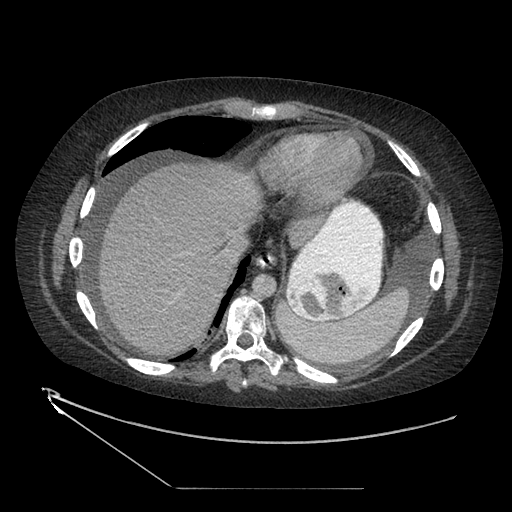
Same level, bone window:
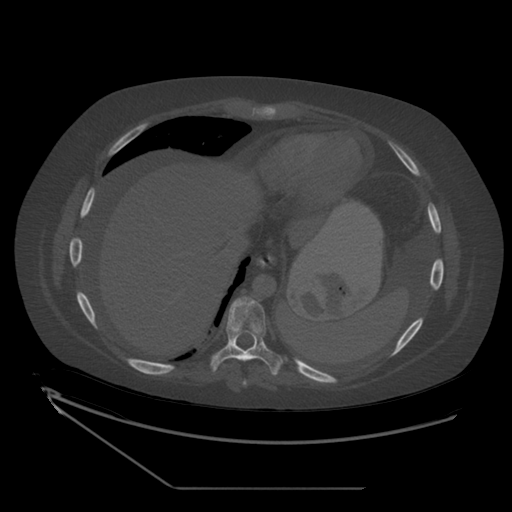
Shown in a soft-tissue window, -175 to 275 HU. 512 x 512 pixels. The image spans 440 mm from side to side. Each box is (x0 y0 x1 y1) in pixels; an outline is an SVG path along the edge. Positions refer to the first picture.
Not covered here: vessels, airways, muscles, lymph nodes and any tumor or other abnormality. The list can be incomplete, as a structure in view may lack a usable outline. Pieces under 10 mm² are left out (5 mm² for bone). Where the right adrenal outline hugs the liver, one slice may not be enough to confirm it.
CT, axial slice, boy aged 16, IV and oral contrast given.
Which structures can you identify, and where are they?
Liver: outline M177 162H211L237 168L257 179L262 192L255 219L247 233V245L226 283L207 330L185 351L166 356L139 349L114 327L100 294L98 263L106 227L125 194L147 174Z; outline M325 212L327 213V216L319 227L303 243L295 248H292L287 236L289 224L293 220L312 214Z
Right lung: outline M180 116L230 118L248 124L251 129L220 155H200L174 147H164L136 155L111 170L105 171L110 159L145 130Z; outline M245 259L248 261V263L245 266V275L243 277V280L233 290L223 310V313L217 322L216 317L223 298L228 293L229 288L236 277L240 263Z
Spinal canal: (238 333 253 346)
Esophagus: (255 251 276 268)
Heart: outline M338 129L352 134L362 150L364 161L355 179L337 200L315 209L301 210L268 189L258 164L274 143L293 134Z
Spleen: outline M401 285L408 288V307L401 327L381 348L353 361L324 364L308 360L289 346L276 325V306L282 300L286 301L296 316L304 320L334 322L358 313Z
Stomach: outline M356 201L372 210L381 222V285L368 303L350 313L330 319H308L289 303L287 282L290 268L334 210L341 204Z
Skeleton: (69 237 83 266); outline M79 291L87 296L91 304L95 313V321L97 328L94 327L88 320L79 306L76 298V295Z; outline M90 188H93L95 191L94 199L89 211L83 217H81L80 211L82 204Z; outline M148 121L150 123L132 139L114 153L110 155L108 154L110 148L123 135L140 124L146 123Z; (127 358 174 375); outline M242 296H247L261 305L272 328L271 333L267 332L262 339L269 350L285 358L274 376L268 366L258 358L244 361L227 358L219 364L214 372L210 367L212 356L223 348L228 340L226 323L230 306L234 300Z with a hole M242 333L250 334L254 340L253 345L246 350L236 343L238 336Z; (252 105 276 119); outline M297 357L307 364L334 377L336 380L335 382L321 383L307 378L301 374L297 369V364L295 361Z; outline M389 141L400 147L412 159L420 172L419 175L412 173L405 166L389 144Z; outline M419 317L422 319V324L417 332L397 353L391 355L399 337L407 327Z; (427 203 441 233); (429 258 443 290)
Outer skin contour: outline M205 76L288 78L380 94L424 110L453 134L493 202L503 243L499 286L489 325L477 350L458 373L419 391L359 405L307 410L265 406L246 409L193 403L119 385L62 361L44 344L26 310L14 256L20 209L40 168L63 134L105 96L153 82Z